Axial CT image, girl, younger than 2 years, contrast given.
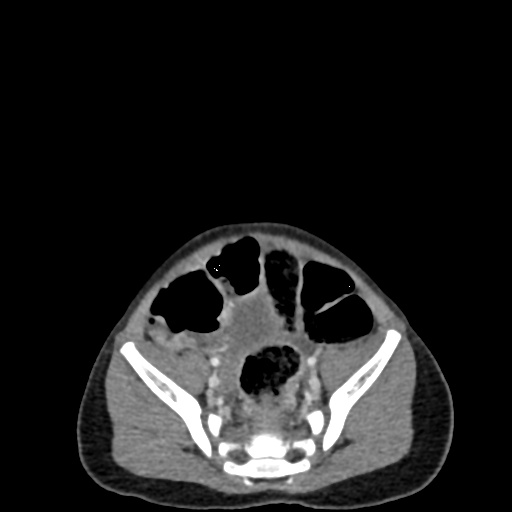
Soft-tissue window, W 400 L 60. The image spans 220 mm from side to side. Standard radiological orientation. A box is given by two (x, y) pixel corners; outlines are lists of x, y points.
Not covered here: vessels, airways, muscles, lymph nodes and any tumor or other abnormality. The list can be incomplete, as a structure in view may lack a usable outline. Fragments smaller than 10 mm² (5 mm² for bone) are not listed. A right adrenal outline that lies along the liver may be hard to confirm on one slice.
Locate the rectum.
Outline (300, 379) (301, 381) (297, 392) (294, 408) (287, 417) (272, 425) (258, 425) (252, 422) (247, 417) (241, 405) (241, 402) (246, 404) (259, 404) (270, 401) (282, 394).
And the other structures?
- Small intestine: outline (244, 234) (253, 234) (263, 243) (261, 287) (238, 301) (231, 311) (229, 342) (242, 354) (242, 358) (235, 377) (235, 391) (226, 393) (219, 390) (220, 356) (216, 352) (161, 348) (147, 335) (144, 320) (153, 294) (164, 281) (195, 266) (228, 240)
- Large intestine: outline (270, 245) (287, 246) (315, 260) (345, 269) (371, 307) (375, 325) (365, 338) (350, 345) (311, 347) (305, 356) (301, 377) (270, 399) (246, 402) (237, 390) (243, 358) (274, 341) (280, 333) (280, 321) (261, 273) (263, 251)
- Urinary bladder: (231, 289)-(278, 353)
- Skeleton: outline (127, 342) (132, 342) (137, 351) (150, 364) (196, 400) (201, 410) (199, 415) (201, 426) (210, 444) (211, 454) (209, 456) (194, 441) (181, 416) (151, 390) (120, 351) (122, 346); (208, 414)-(221, 435); (218, 442)-(239, 455); outline (261, 434) (275, 436) (281, 440) (284, 446) (286, 444) (288, 446) (282, 457) (284, 460) (291, 464) (295, 464) (306, 459) (309, 462) (309, 467) (304, 471) (269, 477) (253, 477) (228, 473) (224, 469) (224, 464) (227, 461) (239, 466) (247, 463) (252, 457) (245, 446) (250, 446) (253, 438); (294, 439)-(315, 455); (307, 411)-(323, 434); outline (389, 330) (395, 330) (400, 335) (395, 348) (378, 376) (349, 409) (338, 437) (325, 450) (323, 448) (323, 439) (331, 418) (329, 406) (331, 396) (373, 357) (384, 342)
- Outer skin contour: outline (252, 222) (290, 224) (331, 244) (397, 305) (437, 361) (451, 394) (453, 433) (441, 468) (418, 491) (349, 511) (315, 509) (283, 502) (235, 510) (193, 510) (116, 493) (99, 485) (84, 468) (76, 439) (80, 402) (96, 357) (122, 313) (156, 268) (187, 240) (218, 226)